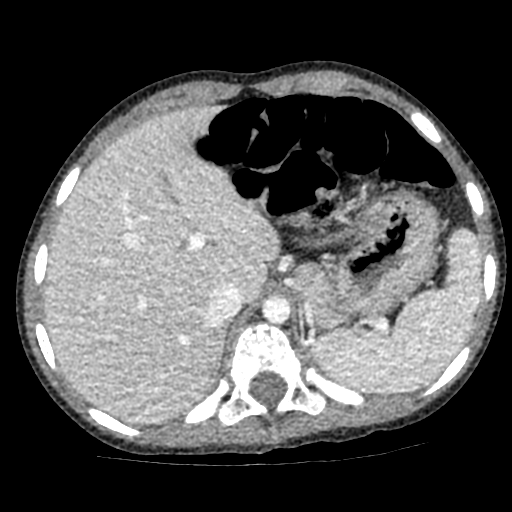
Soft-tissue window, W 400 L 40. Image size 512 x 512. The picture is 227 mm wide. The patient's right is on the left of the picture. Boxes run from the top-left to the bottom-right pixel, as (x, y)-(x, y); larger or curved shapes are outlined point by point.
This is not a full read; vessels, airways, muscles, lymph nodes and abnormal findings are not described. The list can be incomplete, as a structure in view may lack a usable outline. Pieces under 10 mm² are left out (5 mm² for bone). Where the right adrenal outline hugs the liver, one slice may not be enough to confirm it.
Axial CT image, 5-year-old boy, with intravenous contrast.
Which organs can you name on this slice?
Vertebral canal, liver, spleen, stomach, pancreas, large bowel, right adrenal and left adrenal.
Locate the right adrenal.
At (214, 328)-(225, 375).
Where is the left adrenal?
At (298, 304)-(305, 338).
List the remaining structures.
- Vertebral canal: (248, 370)-(287, 408)
- Liver: outline (205, 105) (221, 106) (211, 114) (202, 130) (189, 139) (192, 153) (225, 175) (233, 191) (271, 226) (279, 247) (276, 255) (266, 261) (267, 276) (253, 303) (247, 303) (238, 288) (229, 283) (217, 292) (209, 305) (205, 318) (210, 325) (220, 329) (220, 336) (206, 393) (195, 404) (169, 419) (131, 423) (86, 399) (69, 382) (60, 366) (44, 316) (50, 248) (69, 194) (106, 148) (128, 130) (156, 114); area 95.3 cm²
- Spleen: outline (460, 227) (472, 231) (479, 243) (481, 296) (467, 340) (440, 375) (430, 385) (414, 393) (378, 394) (354, 389) (324, 373) (310, 355) (314, 339) (342, 326) (356, 326) (389, 336) (394, 331) (400, 311) (409, 300) (426, 289) (440, 287) (447, 282) (448, 239) (452, 231); area 25.8 cm²
- Stomach: outline (404, 191) (421, 194) (439, 212) (441, 237) (437, 265) (419, 287) (390, 310) (359, 316) (348, 308) (333, 284) (337, 266) (358, 242) (353, 240) (315, 248) (307, 247) (303, 242) (353, 226) (368, 203); area 20.1 cm²
- Pancreas: outline (304, 262) (312, 263) (329, 278) (333, 289) (352, 315) (351, 320) (325, 330) (317, 327) (308, 304) (297, 293) (294, 287) (294, 270); area 4.4 cm²
- Large bowel: outline (302, 92) (358, 94) (389, 104) (446, 157) (455, 172) (455, 182) (445, 188) (382, 178) (349, 182) (339, 214) (327, 225) (296, 228) (270, 217) (238, 193) (222, 168) (197, 155) (191, 140) (204, 130) (218, 111) (237, 100) (255, 94) (278, 96); area 44.8 cm²
- Bone: (34, 245)-(48, 283); (36, 324)-(55, 368); (56, 168)-(79, 204); outline (91, 409) (97, 409) (111, 416) (120, 423) (136, 430) (138, 433) (130, 436) (110, 429) (98, 423) (91, 416) (89, 412); outline (221, 380) (224, 380) (227, 383) (228, 388) (219, 398) (213, 414) (204, 420) (194, 423) (188, 423) (186, 421) (186, 417) (189, 412) (208, 396) (211, 395) (218, 388); outline (260, 324) (273, 326) (285, 335) (300, 364) (301, 381) (312, 394) (318, 394) (325, 402) (321, 411) (316, 414) (300, 409) (279, 411) (277, 407) (288, 389) (288, 384) (274, 370) (260, 369) (250, 378) (247, 392) (266, 409) (265, 412) (247, 415) (229, 425) (221, 421) (219, 410) (231, 398) (236, 386) (230, 373) (238, 339) (246, 329); outline (310, 368) (312, 368) (318, 375) (324, 379) (356, 392) (362, 398) (361, 403) (355, 405) (340, 402) (326, 394) (311, 380) (306, 379) (306, 372); (412, 113)-(440, 142); outline (464, 348) (468, 348) (469, 351) (467, 358) (459, 371) (443, 385) (431, 393) (425, 394) (440, 378) (448, 366); (466, 183)-(483, 214); (483, 255)-(495, 298)
- Body surface (skin): outline (305, 61) (354, 65) (396, 84) (441, 122) (484, 178) (497, 207) (509, 249) (507, 270) (510, 270) (510, 277) (495, 327) (479, 362) (453, 396) (431, 414) (400, 428) (356, 439) (258, 455) (141, 455) (107, 445) (78, 425) (53, 400) (34, 372) (20, 338) (16, 315) (18, 267) (26, 237) (48, 187) (92, 126) (120, 101) (149, 84) (191, 71) (255, 72)